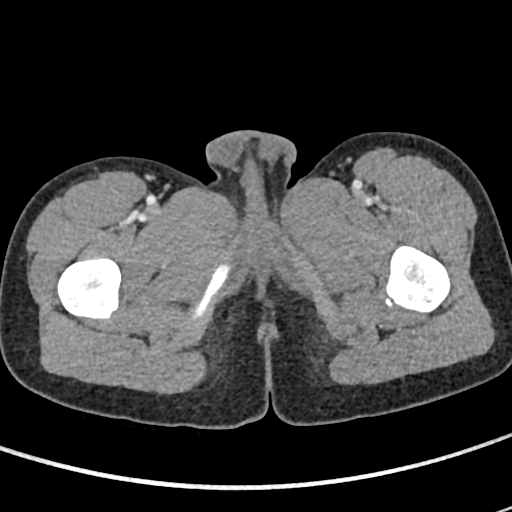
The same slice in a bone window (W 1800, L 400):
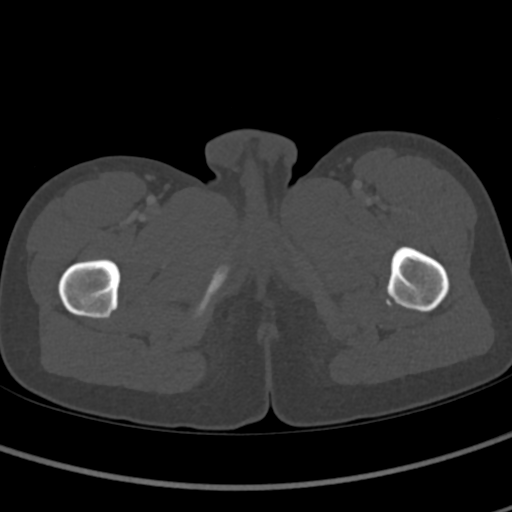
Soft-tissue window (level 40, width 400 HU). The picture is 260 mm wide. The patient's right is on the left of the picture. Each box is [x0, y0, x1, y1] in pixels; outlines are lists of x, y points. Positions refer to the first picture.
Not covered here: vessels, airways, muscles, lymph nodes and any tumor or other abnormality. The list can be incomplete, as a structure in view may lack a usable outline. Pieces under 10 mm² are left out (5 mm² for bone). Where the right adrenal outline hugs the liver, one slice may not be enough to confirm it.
Pediatric CT, axial slice, male aged 8, with contrast.
Structures:
| Label | Position |
|---|---|
| Gonads (testes) | [205, 132, 244, 165]; [258, 137, 282, 160]; 3.8 cm² |
| Right proximal femur | outline 93,258 110,259 116,263 121,272 118,308 109,318 72,315 58,296 57,283 62,272 74,262; 8.5 cm² |
| Other bones | outline 221,266 225,266 227,268 225,278 220,286 210,296 203,311 200,314 197,314 196,311 205,295 212,277 217,269; outline 401,246 409,246 428,255 439,262 447,273 449,279 448,292 439,304 430,311 422,312 406,308 396,303 386,290 391,258 |
| Skin surface | outline 237,130 259,130 283,137 292,145 297,164 303,169 344,140 369,132 417,134 456,154 483,186 510,245 510,371 463,393 390,415 317,426 297,426 265,417 233,429 157,427 100,417 63,407 23,387 1,364 0,273 1,255 31,197 65,170 111,156 146,158 200,176 207,169 205,144 210,139 213,141 |